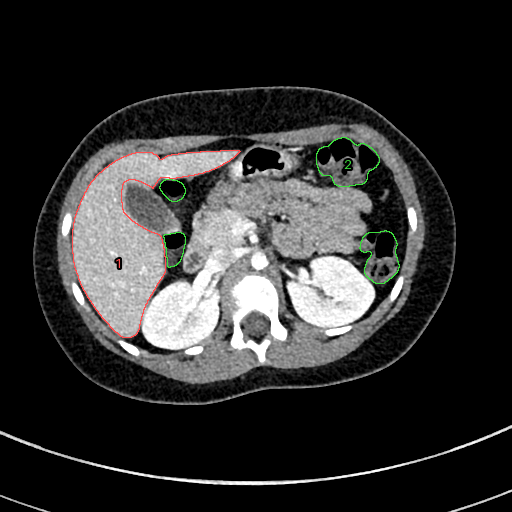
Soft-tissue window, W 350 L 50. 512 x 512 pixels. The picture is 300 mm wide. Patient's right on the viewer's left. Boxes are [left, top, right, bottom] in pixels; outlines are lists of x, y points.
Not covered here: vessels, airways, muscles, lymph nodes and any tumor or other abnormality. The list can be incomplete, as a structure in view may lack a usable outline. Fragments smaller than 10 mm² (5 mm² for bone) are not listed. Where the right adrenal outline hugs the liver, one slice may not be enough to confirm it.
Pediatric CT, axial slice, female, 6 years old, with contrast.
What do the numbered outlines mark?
1: liver
2: large intestine
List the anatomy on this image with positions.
[{"structure": "spinal canal", "location": ["[242, 311, 269, 337]"]},
{"structure": "liver", "location": ["outline 220,150 240,151 229,161 203,173 161,177 153,188 134,179 123,183 123,211 139,225 161,236 165,272 145,305 137,333 131,337 120,336 93,306 74,267 72,229 84,192 105,167 131,153 152,152 161,159 171,154"]},
{"structure": "gallbladder", "location": ["outline 130,181 141,184 153,191 179,221 181,225 180,228 175,231 157,232 142,225 131,217 127,213 123,202 125,184"]},
{"structure": "stomach", "location": ["outline 257,143 275,146 294,156 297,159 295,169 287,175 280,177 248,177 240,181 233,188 220,209 209,206 207,198 220,177 240,154"]},
{"structure": "pancreas", "location": ["[201, 210, 245, 247]"]},
{"structure": "duodenum", "location": ["outline 202,206 207,206 214,212 209,224 199,235 199,242 208,250 208,253 202,266 197,271 193,273 187,273 182,268 182,260 192,234 194,213"]},
{"structure": "small intestine", "location": ["outline 256,178 279,181 297,178 312,186 352,187 365,192 371,200 372,209 369,213 359,212 366,229 355,238 358,242 356,251 350,254 317,252 303,259 282,256 273,244 272,227 267,220 226,207 240,183"]},
{"structure": "large intestine", "location": ["[159, 179, 185, 201]", "[163, 232, 185, 267]", "[316, 137, 379, 186]", "[359, 230, 399, 283]"]},
{"structure": "right kidney", "location": ["outline 177,280 186,280 191,285 191,304 198,304 218,289 219,316 212,332 201,341 183,349 165,349 152,345 144,337 142,323 146,309 154,296"]},
{"structure": "left kidney", "location": ["outline 328,255 343,258 352,264 370,282 375,291 372,303 359,318 338,327 319,327 302,319 294,309 286,287 287,280 310,286 310,261"]},
{"structure": "bones", "location": ["[62, 214, 71, 235]", "[72, 283, 84, 304]", "[120, 341, 139, 355]", "[185, 346, 202, 354]", "outline 248,276 265,278 271,283 277,295 278,321 286,331 284,339 274,337 270,332 271,322 269,317 257,309 250,310 241,318 238,324 244,343 251,340 259,345 265,340 269,341 264,353 265,359 262,362 259,360 257,353 251,348 244,347 238,349 231,344 234,333 233,316 239,309 236,303 237,298 233,295 232,291 239,282", "[326, 326, 350, 335]", "[390, 277, 403, 299]", "[408, 208, 416, 230]"]},
{"structure": "skin surface", "location": ["outline 255,86 313,87 352,97 385,117 427,158 447,191 455,221 453,271 439,307 418,339 397,360 379,371 342,383 266,389 196,405 141,401 101,387 81,373 67,357 50,330 38,299 32,258 34,234 50,188 82,139 98,123 125,106 165,94"]}]